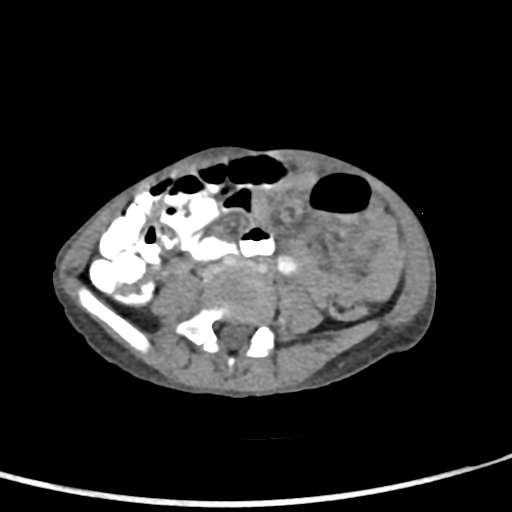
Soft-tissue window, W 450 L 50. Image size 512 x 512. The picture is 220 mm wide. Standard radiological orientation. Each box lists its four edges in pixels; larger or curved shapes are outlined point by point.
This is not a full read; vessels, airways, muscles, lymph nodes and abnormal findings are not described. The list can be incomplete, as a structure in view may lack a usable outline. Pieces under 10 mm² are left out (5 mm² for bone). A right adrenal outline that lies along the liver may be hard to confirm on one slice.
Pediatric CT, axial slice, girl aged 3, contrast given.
Structures:
[{"structure": "large intestine", "location": ["outline (124, 247) (133, 247) (142, 255) (155, 279) (155, 292) (152, 298) (141, 305) (129, 306) (118, 302) (98, 289) (90, 277) (90, 267) (96, 259) (101, 258) (112, 262)", "outline (360, 296) (364, 297) (369, 304) (369, 310) (365, 315) (354, 320) (341, 320) (331, 315) (329, 310) (329, 304) (332, 299)"], "area": "6.6 cm²"},
{"structure": "small intestine", "location": ["outline (253, 153) (272, 153) (292, 170) (307, 167) (319, 172) (347, 171) (370, 182) (374, 193) (395, 221) (403, 249) (399, 281) (387, 300) (372, 301) (364, 295) (337, 296) (330, 298) (327, 306) (321, 308) (299, 281) (282, 274) (275, 260) (268, 256) (245, 258) (223, 255) (187, 271) (158, 278) (144, 255) (133, 245) (122, 246) (113, 259) (101, 255) (98, 246) (102, 234) (121, 207) (147, 184) (168, 174)"], "area": "54.3 cm²"},
{"structure": "bones", "location": ["outline (82, 289) (88, 291) (100, 303) (141, 333) (148, 343) (146, 350) (142, 351) (133, 346) (105, 321) (89, 311) (80, 300) (79, 292)", "outline (222, 308) (225, 311) (221, 317) (214, 320) (211, 324) (212, 331) (216, 337) (216, 351) (210, 352) (205, 350) (202, 344) (197, 344) (184, 334) (179, 333) (176, 330) (181, 323) (192, 319) (203, 310) (218, 310)", "outline (262, 326) (266, 327) (272, 333) (273, 345) (267, 351) (267, 354) (264, 356) (249, 356) (247, 355) (247, 352) (250, 348) (251, 340) (254, 334)"]},
{"structure": "skin surface", "location": ["outline (219, 144) (301, 148) (319, 152) (350, 169) (368, 172) (399, 194) (425, 231) (435, 267) (433, 312) (419, 340) (407, 349) (334, 383) (257, 397) (228, 397) (163, 387) (131, 375) (100, 356) (71, 324) (56, 295) (53, 273) (60, 250) (98, 209) (118, 193) (188, 156)"]}]